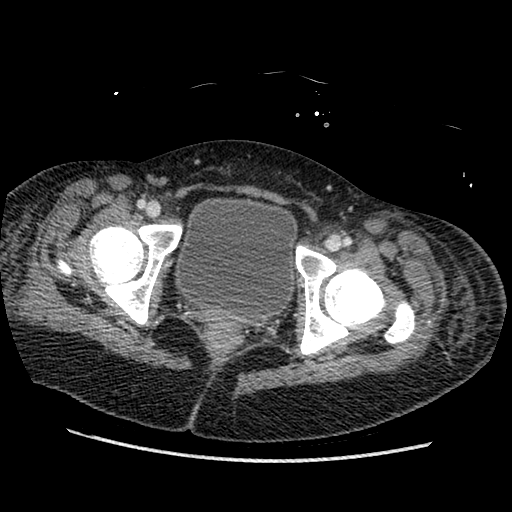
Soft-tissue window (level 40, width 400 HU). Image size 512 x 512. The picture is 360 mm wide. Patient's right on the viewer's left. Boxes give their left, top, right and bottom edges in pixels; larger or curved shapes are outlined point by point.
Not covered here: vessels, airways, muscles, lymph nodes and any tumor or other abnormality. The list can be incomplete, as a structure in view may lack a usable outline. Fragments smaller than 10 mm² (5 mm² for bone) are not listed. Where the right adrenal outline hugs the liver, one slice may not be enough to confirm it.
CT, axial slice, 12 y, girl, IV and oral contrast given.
Outlined structures:
[{"structure": "right femoral head", "location": ["left=56, top=258, right=70, bottom=275", "outline (109, 227) (127, 229) (141, 244) (142, 258) (139, 269) (127, 281) (104, 283) (93, 275) (88, 265) (88, 245) (90, 240) (97, 232)"]},
{"structure": "urinary bladder", "location": ["outline (226, 198) (282, 208) (295, 223) (291, 254) (292, 290) (285, 305) (271, 316) (254, 317) (207, 309) (189, 301) (178, 285) (177, 263) (190, 216) (202, 202)"]},
{"structure": "uterus and cervix", "location": ["outline (205, 312) (243, 316) (248, 320) (248, 323) (243, 327) (233, 330) (214, 329) (200, 321) (200, 315)"]},
{"structure": "rectum", "location": ["outline (209, 331) (214, 331) (223, 334) (242, 332) (244, 335) (244, 339) (242, 344) (234, 352) (227, 356) (220, 357) (214, 353) (208, 343) (206, 333)"]},
{"structure": "left femoral head", "location": ["outline (350, 269) (357, 269) (369, 276) (379, 286) (384, 298) (383, 307) (373, 317) (360, 325) (353, 326) (344, 325) (331, 317) (326, 310) (324, 302) (325, 289) (329, 281) (337, 274)", "outline (402, 304) (411, 307) (413, 313) (413, 330) (410, 335) (405, 339) (397, 342) (390, 342) (386, 339) (385, 335) (396, 321) (398, 307)"]},
{"structure": "other bones", "location": ["outline (152, 224) (178, 225) (181, 228) (181, 234) (177, 245) (163, 257) (150, 294) (147, 319) (140, 324) (132, 319) (107, 294) (105, 288) (108, 284) (118, 284) (129, 280) (136, 281) (143, 275) (148, 261) (149, 246) (140, 237) (138, 230) (142, 226)", "outline (298, 246) (317, 252) (335, 264) (335, 271) (324, 277) (320, 284) (318, 293) (319, 308) (325, 316) (332, 318) (348, 331) (348, 334) (342, 338) (309, 354) (302, 353) (300, 349) (305, 326) (305, 280) (295, 262) (296, 248)"]},
{"structure": "skin surface", "location": ["outline (215, 140) (262, 142) (296, 152) (329, 168) (375, 198) (439, 218) (467, 233) (492, 261) (505, 292) (503, 319) (485, 364) (432, 403) (385, 425) (330, 439) (271, 445) (221, 444) (189, 433) (147, 429) (97, 413) (39, 384) (20, 354) (1, 295) (1, 217) (10, 193) (38, 172) (59, 164) (83, 160) (139, 162) (178, 148)"]}]